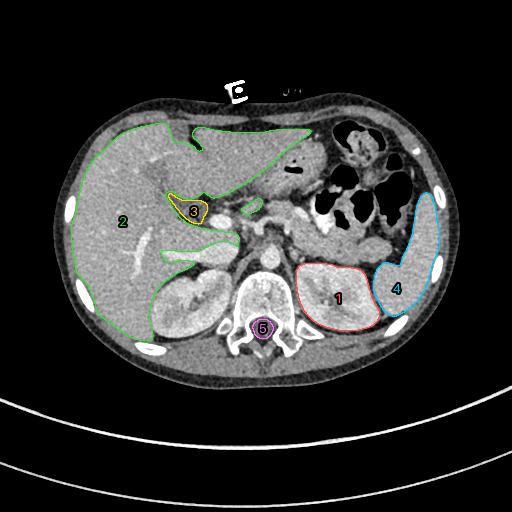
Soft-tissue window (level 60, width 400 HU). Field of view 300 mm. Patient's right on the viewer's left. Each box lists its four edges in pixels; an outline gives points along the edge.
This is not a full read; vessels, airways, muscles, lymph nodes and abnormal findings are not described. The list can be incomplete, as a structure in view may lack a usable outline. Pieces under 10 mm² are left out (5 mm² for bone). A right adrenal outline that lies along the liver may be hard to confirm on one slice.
Transverse CT slice, 10 y, girl, with contrast.
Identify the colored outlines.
1: left kidney
2: liver
3: gallbladder
4: spleen
5: spinal canal
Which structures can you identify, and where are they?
| Structure | Location |
|---|---|
| Liver | outline (155, 123) (165, 123) (174, 142) (190, 144) (199, 151) (202, 147) (192, 136) (197, 127) (231, 132) (311, 131) (252, 179) (219, 197) (213, 198) (203, 192) (186, 199) (172, 191) (166, 193) (173, 209) (187, 223) (235, 233) (239, 241) (237, 246) (219, 241) (198, 251) (163, 250) (161, 254) (168, 262) (189, 260) (194, 264) (167, 279) (156, 291) (149, 314) (153, 336) (150, 340) (139, 340) (126, 335) (96, 312) (90, 290) (75, 269) (71, 224) (82, 180) (94, 158) (123, 132); left=241, top=198, right=262, bottom=214 |
| Right kidney | outline (211, 269) (225, 271) (232, 281) (229, 302) (220, 316) (205, 329) (183, 337) (167, 337) (156, 332) (152, 326) (151, 314) (154, 300) (160, 290) (173, 280) (181, 277) (195, 280) (202, 272) |
| Gallbladder | outline (169, 193) (182, 200) (201, 200) (205, 202) (207, 204) (207, 211) (201, 223) (193, 223) (186, 219) (169, 199) |
| Spinal canal | left=252, top=319, right=273, bottom=338 |
| Stomach | outline (302, 141) (317, 141) (323, 145) (327, 157) (327, 162) (323, 169) (312, 180) (287, 195) (270, 198) (257, 193) (252, 187) (252, 182) (282, 155) |
| Pancreas | outline (273, 200) (289, 200) (295, 213) (301, 219) (313, 225) (324, 238) (352, 247) (371, 236) (378, 236) (388, 242) (392, 249) (382, 259) (374, 262) (359, 260) (354, 265) (329, 261) (321, 255) (315, 257) (295, 244) (291, 223) (286, 217) (269, 213) (266, 210) (266, 205) |
| Left adrenal gland | left=290, top=253, right=296, bottom=261 |
| Left kidney | outline (304, 263) (326, 263) (361, 270) (366, 276) (371, 296) (379, 310) (377, 321) (358, 330) (338, 330) (313, 321) (303, 310) (296, 287) (296, 269) |
| Small intestine | outline (338, 162) (359, 170) (377, 167) (383, 174) (381, 179) (377, 179) (371, 185) (375, 204) (373, 219) (365, 229) (364, 236) (352, 245) (323, 234) (314, 222) (310, 210) (310, 198) (313, 192) (329, 182) (330, 171) |
| Large intestine | outline (345, 119) (379, 129) (388, 143) (389, 150) (399, 152) (403, 157) (403, 168) (413, 182) (414, 191) (411, 202) (406, 208) (405, 225) (392, 234) (385, 233) (382, 228) (373, 192) (374, 185) (388, 176) (383, 170) (387, 155) (380, 156) (366, 167) (350, 164) (332, 137) (333, 126) |
| Spleen | outline (425, 192) (432, 196) (435, 206) (439, 230) (438, 251) (421, 296) (407, 310) (392, 316) (382, 309) (374, 294) (374, 275) (376, 269) (384, 262) (400, 264) (412, 234) (416, 205) |
| Skeleton | left=65, top=197, right=75, bottom=220; left=76, top=281, right=93, bottom=310; left=136, top=342, right=165, bottom=355; outline (258, 272) (274, 274) (285, 282) (291, 295) (294, 322) (296, 324) (300, 321) (305, 322) (318, 331) (321, 337) (315, 339) (303, 337) (300, 345) (287, 356) (273, 339) (278, 324) (267, 315) (260, 315) (249, 323) (251, 339) (240, 343) (235, 353) (231, 351) (228, 334) (232, 327) (222, 322) (226, 318) (230, 320) (233, 318) (239, 288) (249, 276); left=386, top=316, right=407, bottom=335; left=432, top=257, right=442, bottom=280; left=434, top=187, right=445, bottom=207 |
| Outer skin contour | outline (331, 92) (364, 96) (402, 116) (429, 143) (453, 189) (459, 214) (457, 255) (445, 292) (421, 328) (392, 353) (366, 367) (336, 379) (297, 387) (192, 387) (149, 373) (99, 341) (80, 320) (70, 302) (58, 268) (52, 235) (56, 201) (66, 173) (82, 145) (94, 132) (119, 112) (155, 98) (188, 98) (238, 105) (293, 103) (308, 96) |